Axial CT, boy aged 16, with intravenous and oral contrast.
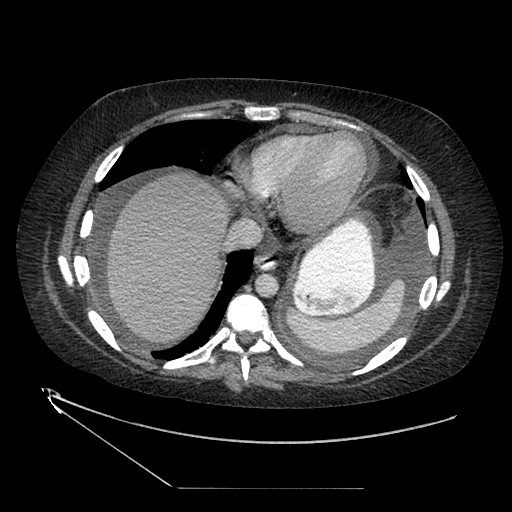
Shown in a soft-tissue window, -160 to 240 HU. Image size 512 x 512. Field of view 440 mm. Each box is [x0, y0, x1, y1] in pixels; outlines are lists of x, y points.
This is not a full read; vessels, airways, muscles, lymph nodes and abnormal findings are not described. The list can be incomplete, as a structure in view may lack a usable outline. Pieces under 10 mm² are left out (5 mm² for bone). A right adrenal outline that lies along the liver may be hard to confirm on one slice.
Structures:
Spinal canal: [239, 330, 255, 343]
Right lung: outline 186,120 235,120 252,124 256,130 228,151 209,173 170,163 143,169 101,187 102,181 126,147 138,136 151,128; outline 243,250 247,250 253,255 251,270 248,278 234,291 227,302 217,328 207,333 207,340 202,345 198,345 178,357 172,359 157,357 155,355 157,352 177,346 198,329 222,288 229,255 233,252 241,252
Heart: outline 332,129 351,132 362,143 367,155 362,177 348,205 336,219 310,233 292,231 271,207 250,195 242,173 244,159 253,147 272,137 281,134 313,135
Esophagus: [258, 256, 276, 269]
Liver: outline 178,172 193,174 210,185 225,200 229,216 221,239 219,276 203,314 179,338 151,342 136,336 112,303 106,271 107,252 116,222 130,198 153,180
Spleen: outline 396,278 400,278 404,283 404,295 399,314 387,331 361,348 335,354 316,351 307,346 291,330 286,321 286,308 289,304 305,316 317,320 337,321 347,318 376,304
Stomach: outline 352,215 359,216 369,232 375,272 373,289 361,305 345,313 306,313 295,301 300,263 328,232
Bones: outline 60,256 63,256 68,264 72,278 71,285 66,281 61,271 58,259; [73, 256, 89, 285]; [80, 210, 93, 237]; outline 90,311 94,311 97,313 106,323 113,334 115,342 119,347 118,350 110,345 93,326 88,317 88,313; outline 120,146 121,151 113,164 104,176 99,181 96,181 94,178 97,169 101,163 111,152; outline 222,328 227,328 231,333 235,335 235,341 244,353 223,348 222,345 229,339 229,337 227,336 212,348 209,354 209,356 212,359 211,361 207,360 197,364 184,366 181,368 170,369 164,367 167,362 181,358 204,346; [188, 113, 205, 116]; outline 244,294 249,294 261,302 267,315 267,324 269,328 283,348 299,360 302,363 301,365 294,364 282,357 269,341 266,342 270,347 267,350 258,352 251,352 249,350 258,340 264,338 263,331 261,329 254,332 248,330 236,330 227,319 230,303 236,297; [241, 356, 249, 380]; [245, 107, 277, 119]; [337, 121, 359, 129]; outline 401,337 404,337 406,339 405,343 401,349 392,357 366,372 358,374 353,373 363,368 374,356 392,342; outline 408,166 415,171 425,184 429,192 428,200 425,200 416,191 407,171; outline 431,276 435,277 436,279 436,294 438,293 438,290 444,282 449,283 449,288 439,300 436,298 435,294 429,305 423,308 419,302 419,294 424,282; [427, 224, 439, 255]
Skin surface: outline 179,78 270,78 365,90 425,108 449,125 469,152 491,195 503,239 501,274 491,317 477,349 463,368 418,391 373,403 307,410 244,409 192,403 123,389 66,363 50,349 32,322 18,276 16,230 26,195 58,140 96,100 121,88